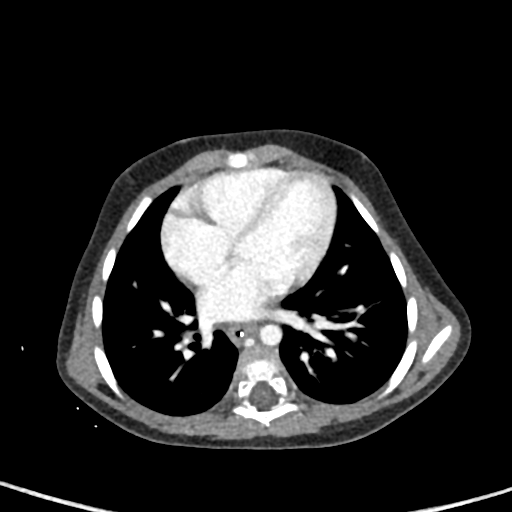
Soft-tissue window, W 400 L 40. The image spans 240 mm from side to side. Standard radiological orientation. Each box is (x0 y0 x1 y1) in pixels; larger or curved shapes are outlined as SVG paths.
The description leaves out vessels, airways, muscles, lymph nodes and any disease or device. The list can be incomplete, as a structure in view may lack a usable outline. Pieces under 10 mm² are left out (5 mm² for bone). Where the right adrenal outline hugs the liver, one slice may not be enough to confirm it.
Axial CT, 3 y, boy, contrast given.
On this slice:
- Right lung: outline M174 187L177 192L161 219L159 247L175 278L193 297L194 312H175L166 300H158L160 307L184 326L173 345V350L181 353L183 361L169 379H175L183 365L196 355L197 348L209 350L217 331L222 332L237 351L235 367L225 392L203 411L187 415L157 411L126 392L106 355L102 331L104 297L118 253L150 205Z with a hole M154 328L162 329L165 335L153 338L151 330Z; area 33.4 cm²
- Heart: outline M252 168L310 172L322 177L333 195V228L315 269L301 285L260 315L213 321L204 315L193 291L167 261L161 242L162 226L175 199L196 182L220 172Z; area 44.5 cm²
- Esophagus: (227 324 258 346)
- Vertebral canal: (250 385 277 410)
- Left lung: outline M335 187L349 197L380 239L405 295L408 330L405 349L388 380L368 397L341 405L317 401L304 394L284 367L278 350L284 324L310 332L328 325L323 318L309 323L282 308L280 303L309 279L328 247L336 218Z; area 38.0 cm²
- Bone: (92 297 101 325); (94 348 118 392); (102 249 115 279); outline M146 197L150 199L149 203L143 210L137 221L129 230L127 227L133 214Z; (229 154 246 167); outline M281 398L283 399V405L287 403L292 404L296 408L271 419L268 422V425L256 419L244 417L234 411L236 408L240 406L245 408L247 406L244 402H247L251 406H253L258 412H268L280 403Z; outline M263 360L274 366L275 370L272 373L271 377L273 379L280 377L283 380L286 388L285 394L278 392L266 379H258L255 381L246 395L240 396L238 394L240 382H247L249 380L246 367L249 364L256 361Z; outline M352 197H354L372 217L377 226V231L373 229L362 216L356 207Z; outline M414 341L416 343V349L412 362L401 380L390 391L385 392L390 385L392 375L400 363L407 347L411 342Z; (391 253 406 286); (407 298 417 330); (423 326 450 362)
- Body surface (skin): outline M263 129H293L325 136L358 150L374 164L412 232L466 313L470 332L466 352L450 376L427 398L382 428L347 443L309 449L249 450L184 447L144 439L112 423L85 404L67 386L58 369V336L78 264L108 192L133 163L185 138Z